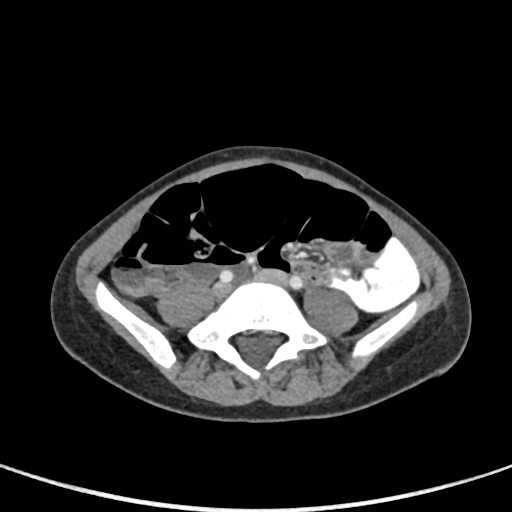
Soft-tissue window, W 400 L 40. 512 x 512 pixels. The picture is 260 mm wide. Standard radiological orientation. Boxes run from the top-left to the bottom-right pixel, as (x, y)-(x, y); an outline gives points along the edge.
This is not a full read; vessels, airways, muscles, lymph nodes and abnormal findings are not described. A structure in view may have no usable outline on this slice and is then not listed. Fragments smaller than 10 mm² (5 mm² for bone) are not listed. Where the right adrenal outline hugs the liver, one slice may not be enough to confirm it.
Transverse CT slice, 6-year-old girl, with contrast.
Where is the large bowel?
Outline (263, 162) (282, 164) (304, 175) (347, 188) (367, 202) (369, 210) (351, 240) (317, 239) (310, 243) (289, 242) (283, 247) (285, 258) (309, 261) (325, 268) (328, 284) (310, 287) (297, 275) (260, 267) (247, 253) (249, 272) (242, 278) (224, 270) (208, 284) (183, 284) (156, 298) (130, 297) (116, 287) (110, 276) (112, 264) (125, 239) (161, 191) (187, 180) (195, 180) (200, 185) (207, 176).
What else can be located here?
- Small bowel: outline (371, 210) (383, 216) (413, 258) (419, 273) (418, 287) (409, 298) (390, 309) (375, 313) (364, 311) (345, 292) (331, 285) (329, 271) (338, 265) (324, 253) (326, 244) (352, 242)
- Bone: outline (100, 284) (126, 309) (153, 327) (165, 338) (175, 358) (169, 366) (166, 367) (156, 361) (122, 323) (101, 308) (96, 297) (96, 291); outline (252, 283) (272, 284) (281, 288) (306, 323) (325, 340) (314, 347) (300, 349) (293, 357) (269, 367) (276, 351) (288, 341) (287, 334) (274, 329) (254, 328) (232, 334) (228, 343) (242, 361) (257, 372) (256, 377) (213, 350) (199, 347) (189, 337) (190, 331) (217, 311) (238, 288); outline (412, 303) (415, 305) (415, 311) (411, 318) (402, 327) (373, 351) (365, 355) (355, 354) (354, 350) (361, 339) (383, 325)
- Body surface (skin): outline (236, 146) (290, 148) (330, 160) (402, 207) (444, 244) (461, 270) (471, 311) (467, 342) (457, 361) (447, 371) (385, 401) (345, 415) (270, 423) (223, 422) (181, 415) (146, 403) (108, 383) (68, 354) (54, 330) (50, 303) (56, 273) (73, 244) (98, 221) (150, 184) (204, 154)